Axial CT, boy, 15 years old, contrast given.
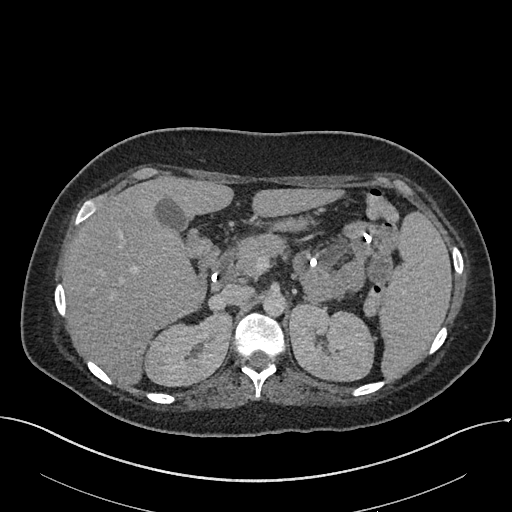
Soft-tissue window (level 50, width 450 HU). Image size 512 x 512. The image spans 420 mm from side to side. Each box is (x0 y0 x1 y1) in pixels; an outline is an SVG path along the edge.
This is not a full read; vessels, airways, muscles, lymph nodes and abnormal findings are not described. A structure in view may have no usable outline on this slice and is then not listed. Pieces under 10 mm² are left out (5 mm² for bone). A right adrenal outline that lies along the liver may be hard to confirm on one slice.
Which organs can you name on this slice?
Spinal canal, liver, gallbladder, spleen, stomach, pancreas, duodenum, small intestine, large intestine, left adrenal gland, right kidney and left kidney.
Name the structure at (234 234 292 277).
Pancreas.
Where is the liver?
Outline M164 177L217 183L229 187L233 197L226 207L199 213L192 219L170 196L164 195L154 203L155 218L181 240L199 283L200 300L192 312L152 335L143 352L140 379L124 384L98 364L84 358L74 346L67 322L63 266L73 236L91 216L119 193Z; (252 189 345 216); 147.4 cm².
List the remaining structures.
Spinal canal: (249 353 269 369)
Gallbladder: (155 197 186 232); 5.4 cm²
Spleen: outline M413 211L421 213L432 223L445 244L450 262L451 292L445 315L428 348L401 374L387 378L381 371L385 344L379 316L396 266L408 265L399 251V237L404 218Z; 54.0 cm²
Stomach: (262 216 315 233); 4.8 cm²
Duodenum: outline M234 247L236 250V256L231 274L221 290L212 292L210 289V276L212 269L221 256L226 251Z; 4.9 cm²
Small intestine: outline M358 218L374 224L386 221L398 228L397 245L391 253L392 269L388 282L375 283L366 276L356 290L344 297L330 301L309 297L304 293L292 265L294 255L302 250L314 253L326 248L346 223Z with a hole M349 251L355 257L336 270L335 262Z; 37.6 cm²
Large intestine: outline M191 227H194L198 230L220 250L219 255L207 271L205 298L201 307L200 302L202 298V287L198 270L199 261L196 258H191L188 256L182 240V236L184 233Z; (363 284 385 316); (365 187 398 223); 17.1 cm²
Left adrenal gland: (302 296 319 305)
Right kidney: outline M216 313L230 315L231 329L225 357L212 374L195 383L177 387L160 385L147 376L144 358L158 334L175 324L194 326Z; 31.4 cm²
Left kidney: outline M300 304L323 309L329 316L340 311L348 312L364 322L374 347L371 369L365 376L352 381L327 380L312 375L299 365L294 355L289 322L291 311Z; 35.3 cm²
Bones: (55 285 65 314); outline M86 202H91L95 206V210L86 218L76 223V218Z; outline M88 362L95 364L109 378L111 382L108 383L96 376L88 367Z; (148 393 173 403); (235 314 283 355); outline M272 364L275 367V371L263 381L259 391V395L256 396V388L254 382L247 374L242 371V368L247 367L258 374Z; outline M378 382H382L383 384L376 390L360 395L354 394V391L361 386Z; outline M443 328H445L446 331V336L443 342L434 351L430 352L435 337Z; (453 248 463 272)
Skin surface: outline M183 126L248 132H357L394 142L428 162L449 181L467 205L491 264L495 321L491 336L477 360L438 395L394 419L345 431L291 430L251 437H192L143 429L105 413L41 371L24 350L20 313L32 253L52 205L64 187L107 148L137 134Z